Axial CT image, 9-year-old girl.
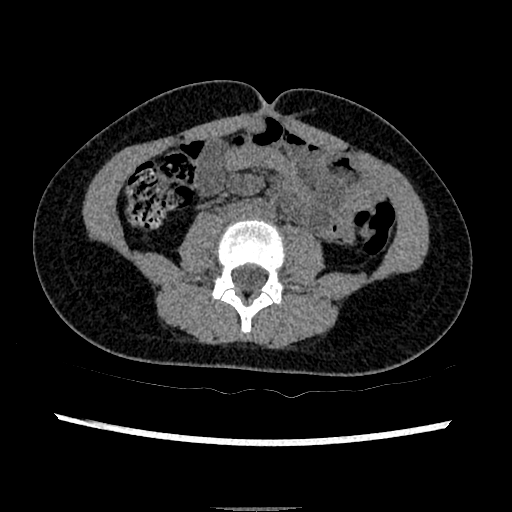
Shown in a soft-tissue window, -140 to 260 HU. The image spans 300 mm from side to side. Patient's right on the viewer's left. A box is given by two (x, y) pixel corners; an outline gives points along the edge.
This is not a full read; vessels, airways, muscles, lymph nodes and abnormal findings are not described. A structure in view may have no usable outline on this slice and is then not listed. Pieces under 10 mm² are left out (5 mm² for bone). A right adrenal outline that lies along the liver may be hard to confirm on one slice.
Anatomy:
Small intestine: outline (262, 116) (275, 118) (294, 134) (326, 151) (357, 157) (382, 184) (385, 197) (352, 213) (350, 221) (355, 238) (350, 244) (334, 237) (322, 237) (296, 223) (263, 189) (247, 195) (228, 190) (211, 196) (198, 192) (198, 164) (178, 145) (210, 137) (225, 140)
Large intestine: outline (172, 150) (183, 152) (196, 164) (192, 201) (183, 209) (170, 210) (163, 223) (154, 229) (135, 227) (130, 224) (124, 211) (126, 180) (139, 162) (143, 160) (159, 162); (353, 200)-(396, 255)
Skeleton: outline (254, 220) (274, 228) (280, 238) (283, 257) (275, 271) (277, 281) (282, 287) (279, 302) (272, 302) (258, 310) (251, 317) (250, 330) (245, 332) (242, 330) (242, 320) (237, 310) (212, 294) (216, 280) (222, 276) (224, 269) (218, 251) (224, 234) (229, 227) (238, 222) with a hole (248, 261) (261, 265) (270, 275) (262, 288) (262, 293) (246, 307) (234, 293) (229, 274) (232, 268)
Outer skin contour: outline (211, 80) (242, 82) (268, 98) (301, 88) (340, 96) (382, 117) (424, 157) (454, 199) (471, 245) (471, 278) (465, 301) (454, 322) (433, 345) (394, 369) (357, 377) (162, 365) (109, 353) (84, 339) (59, 316) (38, 278) (32, 245) (36, 212) (48, 184) (75, 152) (130, 110) (168, 90)